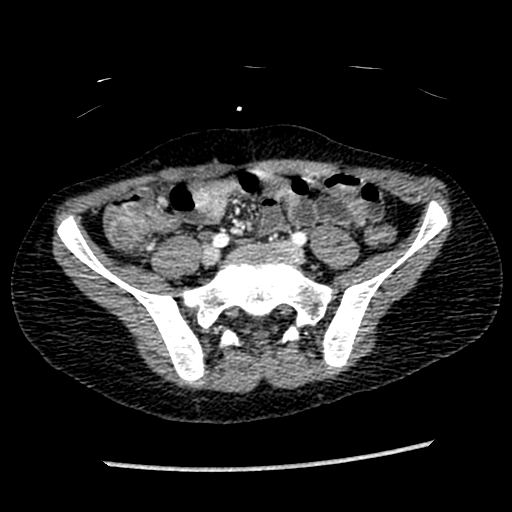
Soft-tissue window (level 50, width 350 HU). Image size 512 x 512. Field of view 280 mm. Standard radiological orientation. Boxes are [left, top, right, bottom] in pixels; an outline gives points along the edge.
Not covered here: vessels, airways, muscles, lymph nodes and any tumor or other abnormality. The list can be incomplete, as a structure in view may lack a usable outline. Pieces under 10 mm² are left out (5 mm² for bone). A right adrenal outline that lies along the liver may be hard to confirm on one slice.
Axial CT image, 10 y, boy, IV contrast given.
Outlined structures:
- Large bowel: outline 145,184 155,188 159,201 169,216 171,227 145,249 134,254 120,253 107,242 102,223 103,210 107,203 119,193; [364, 222, 397, 248]
- Small bowel: outline 250,166 308,177 339,172 352,174 380,188 385,213 380,220 360,230 319,222 289,233 275,232 257,238 258,202 245,194 233,193 217,224 173,225 158,193 161,186 170,182 221,177
- Bone: outline 70,216 94,256 113,275 138,290 149,294 168,295 174,300 180,315 200,346 203,369 200,377 195,380 181,377 146,308 129,291 81,261 65,245 57,230; outline 279,263 291,265 304,277 332,291 323,315 314,323 299,323 298,312 288,303 280,303 264,313 255,314 232,305 224,308 204,328 198,322 199,307 190,306 185,301 185,292 207,285 230,265 260,268 266,264; [222, 330, 235, 345]; [285, 326, 297, 340]; outline 432,201 443,210 446,224 383,279 369,299 345,363 341,366 328,364 324,352 325,334 346,289 379,275 407,252 420,231
- Body surface (skin): outline 270,124 302,126 357,148 422,162 448,174 482,215 499,251 502,292 496,314 487,329 459,351 380,388 290,416 227,425 168,421 137,412 108,400 45,361 22,332 11,297 12,268 17,251 43,204 59,190 111,170 176,136 209,128